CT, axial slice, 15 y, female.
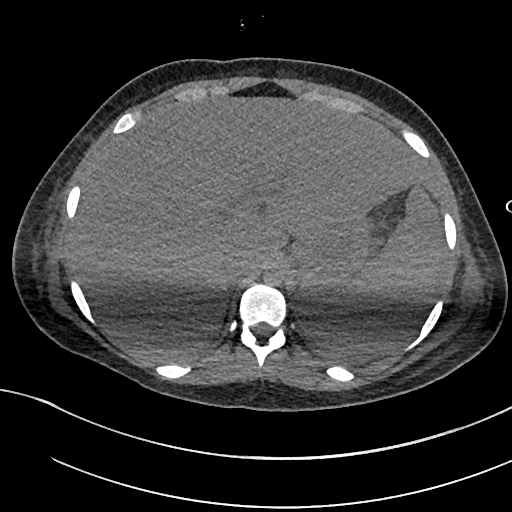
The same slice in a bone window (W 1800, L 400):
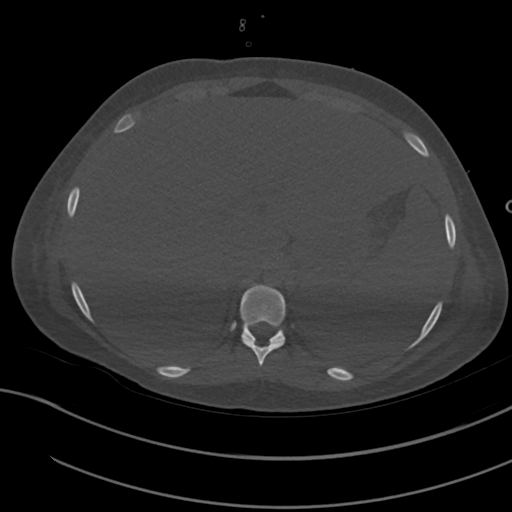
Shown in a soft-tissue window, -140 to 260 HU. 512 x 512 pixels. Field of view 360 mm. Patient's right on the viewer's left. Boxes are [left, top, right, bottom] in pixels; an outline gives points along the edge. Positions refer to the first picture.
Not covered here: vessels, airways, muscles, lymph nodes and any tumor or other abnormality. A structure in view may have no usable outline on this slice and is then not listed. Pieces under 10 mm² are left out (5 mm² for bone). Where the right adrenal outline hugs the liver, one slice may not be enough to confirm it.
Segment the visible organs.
- Liver: outline 228,97 304,102 370,120 398,137 427,163 441,185 444,199 439,204 423,184 412,183 394,191 344,225 318,232 291,234 258,270 234,283 220,331 201,362 191,366 148,364 123,351 103,332 86,296 66,265 64,244 78,208 82,180 114,142 144,121 181,104
- Spinal canal: [251, 323, 274, 339]
- Spleen: outline 415,186 423,187 433,199 444,237 443,275 427,316 410,342 388,362 354,369 317,360 306,347 290,304 295,286 303,280 347,282 352,279 375,258 396,231 405,216 408,193
- Stomach: outline 364,216 368,218 372,230 373,253 363,266 346,281 308,279 300,276 290,254 291,242 295,235 336,230
- Bones: [67, 187, 79, 217]; outline 73,282 76,283 79,287 84,297 89,309 89,314 93,320 92,321 83,313 74,298 72,293; outline 134,109 139,111 139,118 136,120 136,122 124,131 115,132 114,129 118,121 123,116 132,112; [157, 365, 189, 378]; [179, 87, 201, 101]; [212, 86, 227, 95]; [231, 322, 235, 329]; outline 255,285 268,286 278,291 282,295 285,303 285,313 278,325 272,325 266,321 258,321 248,326 249,331 255,338 254,343 260,347 267,346 270,338 280,329 285,338 282,345 273,349 265,356 261,365 258,363 258,359 253,350 242,341 241,337 244,321 240,312 240,303 243,294; outline 311,91 316,92 324,97 332,96 345,102 353,102 360,105 362,108 360,111 357,112 348,112 327,105 323,99 308,100 306,98 306,94; [327, 367, 352, 380]; outline 405,133 411,133 416,135 423,142 427,149 428,155 424,156 417,152 406,140 404,136; outline 439,302 441,302 441,310 435,323 424,337 416,344 410,347 409,346 420,336 424,324 434,307; [444, 214, 456, 248]
- Skin surface: outline 190,58 287,58 331,64 372,76 410,98 433,121 461,163 503,261 510,298 501,324 486,346 448,375 396,397 337,409 279,413 212,407 161,395 61,347 43,333 24,308 12,274 14,240 32,193 66,145 119,88 157,66